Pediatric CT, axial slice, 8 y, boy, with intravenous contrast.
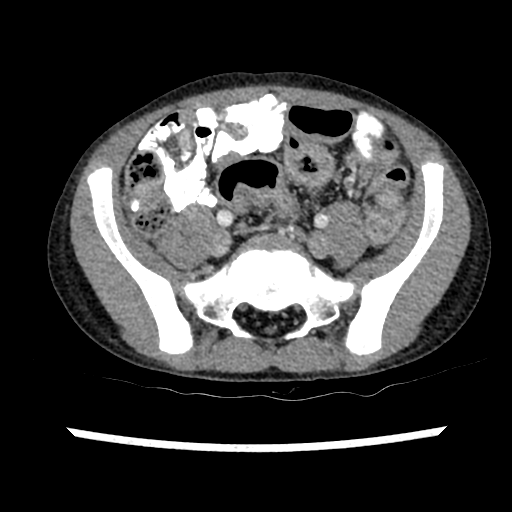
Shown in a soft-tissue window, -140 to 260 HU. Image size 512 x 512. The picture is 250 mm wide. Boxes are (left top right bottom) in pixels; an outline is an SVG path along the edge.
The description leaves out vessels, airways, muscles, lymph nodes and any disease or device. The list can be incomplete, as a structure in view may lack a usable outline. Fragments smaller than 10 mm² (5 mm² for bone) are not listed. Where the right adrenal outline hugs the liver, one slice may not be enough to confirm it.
Structures:
Small intestine at (122 195 138 212); outline M269 92L287 101L283 114L282 160L252 154L229 161L214 173L210 181V191L218 202L216 207L192 204L177 212L163 189L166 173L158 154L152 149L137 146L143 136L156 122L175 110L241 102Z with a hole M170 136L177 140L179 156L184 163L177 171L173 159L163 147Z; outline M360 110H365L371 113L381 120L386 126L380 136L377 151L373 163L370 167L363 165L359 161L352 147V136L356 128L357 115Z. Large intestine at outline M135 151L153 152L163 170L162 191L171 204L172 219L167 230L158 237H146L139 234L131 221V217L140 208V202L125 191L124 175L128 161Z; outline M292 104L343 108L354 113L355 120L349 135L329 148L335 159L333 179L321 186L297 183L284 187L299 206L300 213L293 221L281 217L272 203L251 206L243 215L234 213L213 192L215 176L228 164L248 157L269 158L282 165L285 113Z; outline M386 130L393 134L410 172L411 179L405 190L408 212L399 233L387 244L375 248L370 243L365 230L364 222L368 208L366 192L382 136Z. The bones are at outline M102 167H108L112 172V206L123 243L144 267L169 282L177 308L189 325L192 344L183 353L172 354L159 348L157 324L141 288L115 256L98 229L87 178Z; outline M252 249L268 252L290 250L305 258L312 273L317 268L335 281L349 282L353 284V292L336 304L339 313L336 318L310 328L302 336L289 338L286 336L301 329L308 318L299 303L265 310L240 302L233 309L231 318L250 337L236 336L229 328L200 317L184 287L210 278L224 267H229L243 252Z; outline M427 162L443 166L442 220L438 232L394 296L382 327L381 346L371 353L359 355L346 346V339L350 324L360 308L361 290L371 280L399 265L415 245L421 231L425 206L421 167Z. Skin surface: outline M275 71L320 75L367 90L420 120L453 149L480 193L490 229L489 269L477 306L456 335L428 356L397 369L350 379L283 385L219 383L157 373L114 357L90 340L73 322L56 294L48 270V229L74 165L106 129L178 86L226 72Z.